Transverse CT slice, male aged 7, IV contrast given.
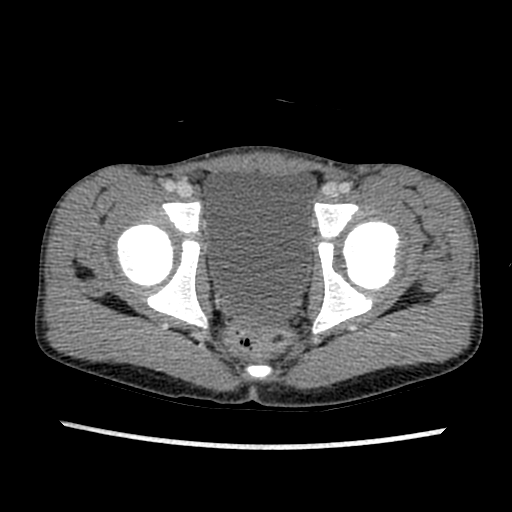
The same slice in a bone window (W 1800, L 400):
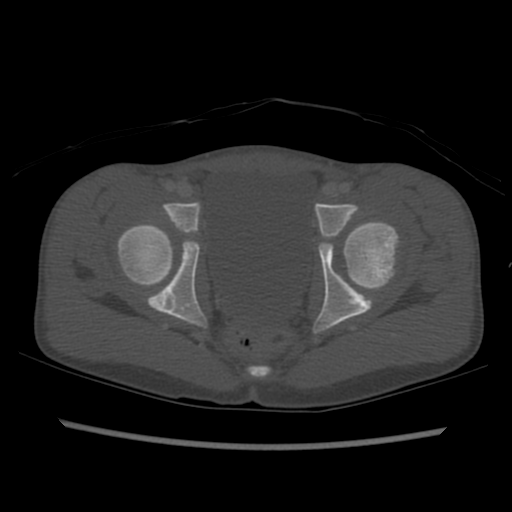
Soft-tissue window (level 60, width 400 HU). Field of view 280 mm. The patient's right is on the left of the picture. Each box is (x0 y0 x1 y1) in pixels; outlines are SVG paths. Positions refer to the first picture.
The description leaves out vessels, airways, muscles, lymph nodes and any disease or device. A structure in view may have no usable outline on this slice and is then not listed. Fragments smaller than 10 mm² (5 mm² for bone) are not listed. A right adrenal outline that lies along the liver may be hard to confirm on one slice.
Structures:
| Label | Position |
|---|---|
| Right femoral head | outline M139 225H152L161 230L167 237L171 248V262L167 274L159 281L148 285L132 280L124 271L119 256L120 238L127 230Z |
| Urinary bladder | outline M215 172L266 176L308 173L315 178L311 202L313 247L310 273L300 306L284 321L270 325L244 323L228 316L216 301L206 250L204 188L206 176Z |
| Rectum | (220 322 296 360) |
| Left femoral head | outline M369 222H382L391 226L395 231L398 243L396 265L392 276L383 285L372 288L359 285L348 275L344 253L349 234L357 227Z |
| Other bones | outline M186 240L196 242L199 245L194 287L197 302L206 318V327L160 312L151 307L147 301L149 296L156 294L173 277L181 263L182 244Z; (162 202 200 233); (248 365 270 377); outline M321 242H328L333 245L331 266L333 270L356 291L363 294L367 299L369 297L372 302L371 307L367 311L314 333L312 329L322 308L325 295L324 278L318 251V246Z; (314 203 357 238) |
| Skin surface | outline M238 146H275L342 162L402 164L449 184L461 196L471 214L479 247L483 325L479 345L472 356L448 373L381 395L340 405L307 408L229 405L165 397L79 371L49 357L38 343L34 320L42 237L60 197L78 180L105 166L163 164Z |